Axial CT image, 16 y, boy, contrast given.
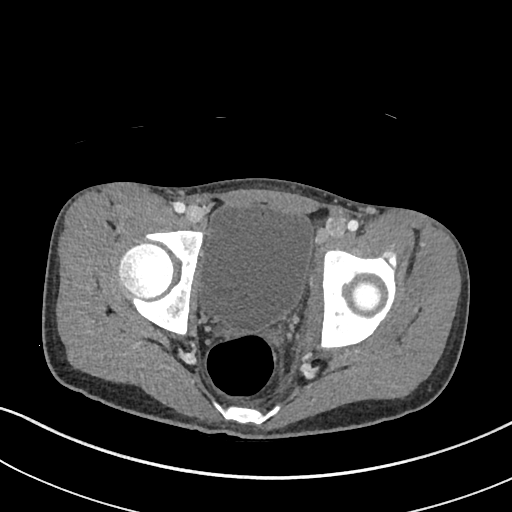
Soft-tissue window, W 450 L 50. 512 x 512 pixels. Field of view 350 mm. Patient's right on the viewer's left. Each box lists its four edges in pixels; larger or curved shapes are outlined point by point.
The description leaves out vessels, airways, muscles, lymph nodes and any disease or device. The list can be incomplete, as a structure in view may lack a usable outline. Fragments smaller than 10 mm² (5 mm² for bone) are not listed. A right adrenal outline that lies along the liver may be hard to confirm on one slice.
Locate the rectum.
Outline (252, 333) (265, 336) (273, 348) (276, 360) (273, 377) (266, 389) (251, 401) (244, 403) (224, 401) (212, 389) (206, 376) (205, 353) (219, 340).
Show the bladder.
Outline (227, 203) (297, 212) (308, 217) (313, 225) (310, 262) (297, 305) (288, 315) (259, 331) (222, 327) (212, 321) (200, 305) (208, 221) (217, 207).
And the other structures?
Head of the right femur: outline (143, 243) (153, 244) (162, 248) (173, 266) (173, 275) (169, 286) (161, 294) (150, 298) (142, 298) (133, 294) (121, 283) (118, 277) (118, 266) (122, 256) (133, 246)
Head of the left femur: outline (362, 280) (368, 280) (375, 283) (381, 292) (381, 300) (378, 306) (372, 311) (361, 311) (356, 308) (352, 302) (352, 288) (356, 283)
Remaining bones: outline (179, 230) (201, 232) (202, 234) (191, 281) (187, 328) (183, 334) (166, 329) (144, 317) (133, 302) (133, 299) (137, 297) (146, 302) (159, 300) (180, 281) (182, 261) (163, 242) (152, 240) (146, 236) (153, 233); outline (215, 403) (225, 412) (231, 407) (247, 408) (257, 411) (262, 416) (265, 416) (277, 406) (279, 408) (274, 414) (257, 424) (252, 421) (240, 422) (234, 419) (227, 419) (216, 407); outline (389, 247) (397, 253) (397, 262) (392, 268) (394, 296) (385, 316) (367, 337) (357, 343) (323, 347) (321, 344) (324, 319) (323, 274) (326, 253) (339, 250) (359, 258) (374, 259) (383, 249) with a hole (360, 272) (374, 273) (384, 281) (388, 289) (386, 305) (371, 318) (354, 314) (341, 295) (341, 286)
Body surface (skin): outline (239, 178) (297, 182) (364, 204) (413, 210) (436, 220) (454, 236) (467, 263) (469, 310) (455, 369) (432, 401) (401, 417) (356, 431) (298, 439) (248, 441) (139, 419) (74, 391) (56, 379) (44, 355) (42, 298) (50, 240) (64, 205) (77, 193) (99, 184) (136, 182) (152, 186) (197, 186)